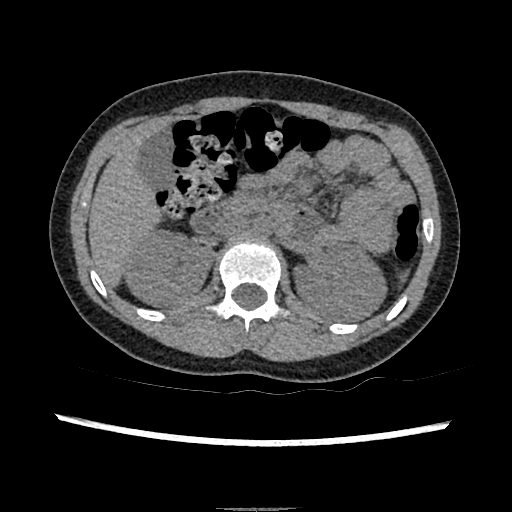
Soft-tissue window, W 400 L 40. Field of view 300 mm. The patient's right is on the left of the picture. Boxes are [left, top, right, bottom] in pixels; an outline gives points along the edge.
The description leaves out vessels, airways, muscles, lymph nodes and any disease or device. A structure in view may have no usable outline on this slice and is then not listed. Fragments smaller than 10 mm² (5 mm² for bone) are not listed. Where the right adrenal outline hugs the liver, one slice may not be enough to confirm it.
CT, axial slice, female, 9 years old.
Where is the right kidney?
Outline 160,230 173,230 195,244 210,246 215,253 197,292 183,303 172,306 157,306 142,301 133,293 124,276 126,259 133,247 142,238.
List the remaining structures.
Spinal canal: [234, 283, 265, 309]
Liver: outline 163,120 169,120 169,125 147,135 137,147 134,157 135,173 150,190 161,217 129,249 120,281 113,286 98,269 90,248 89,215 96,186 108,162 125,140 141,128
Gallbladder: [136, 129, 171, 188]
Spleen: [395, 268, 410, 289]
Pancreas: [231, 191, 265, 203]
Duodenum: outline 272,201 287,202 291,206 291,212 289,215 279,219 267,211 239,213 230,216 214,231 207,234 198,233 192,226 193,215 198,210 206,206 219,203 245,205 267,203
Small intestine: outline 352,134 383,144 389,151 391,165 403,180 410,182 417,198 416,201 402,203 395,211 393,242 386,251 371,253 348,241 312,246 293,239 284,227 284,222 300,202 307,202 328,224 336,224 341,216 343,195 348,190 376,184 372,177 360,175 353,163 337,174 320,165 312,169 301,166 295,179 280,185 260,188 238,185 244,174 268,173 296,151 313,158 332,139 341,141
Large intestine: outline 252,105 265,107 277,119 294,114 326,122 331,128 329,141 322,150 314,153 297,148 272,169 260,173 251,171 240,153 236,158 238,176 234,189 218,199 204,202 181,218 167,215 153,193 172,179 172,124 222,109 237,112; [393, 203, 419, 261]
Left kidney: outline 339,243 349,244 363,251 376,264 385,279 383,300 373,313 362,319 341,321 320,313 302,300 294,284 294,266 319,266 327,250
Bones: [91, 271, 106, 295]; [137, 309, 163, 321]; outline 240,244 255,244 269,248 274,253 280,267 273,298 278,310 267,321 260,317 252,318 247,329 245,320 240,315 232,314 225,318 213,308 224,300 226,293 220,273 220,264 226,253 with a hole 245,281 259,284 268,294 266,302 251,311 242,309 230,296 231,291; [330, 324, 356, 334]; [387, 297, 406, 319]; [424, 219, 433, 240]
Skin surface: outline 234,70 308,76 393,102 424,129 445,168 459,218 459,253 453,281 442,304 425,326 395,354 365,373 331,383 303,384 248,374 190,375 163,369 132,357 99,334 76,310 58,277 50,248 50,210 64,165 87,128 114,102 146,86